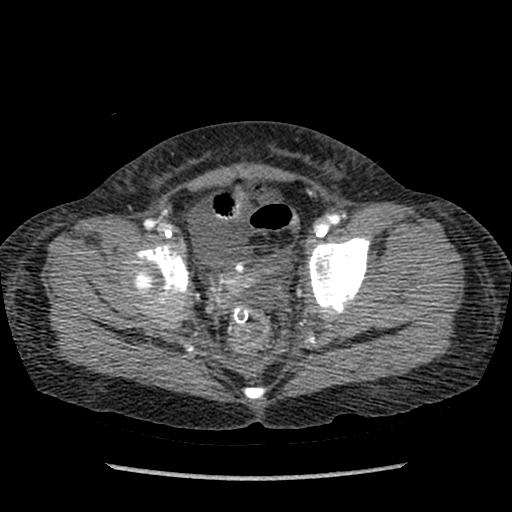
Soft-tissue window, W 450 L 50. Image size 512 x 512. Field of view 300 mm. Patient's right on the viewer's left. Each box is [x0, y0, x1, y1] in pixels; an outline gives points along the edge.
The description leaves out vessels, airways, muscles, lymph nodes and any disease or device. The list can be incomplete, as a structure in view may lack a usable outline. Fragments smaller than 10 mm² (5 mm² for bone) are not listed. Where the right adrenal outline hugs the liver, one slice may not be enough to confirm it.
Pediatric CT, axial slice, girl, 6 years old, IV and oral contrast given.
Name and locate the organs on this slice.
Large intestine at outline 271,203 286,203 290,206 293,213 290,223 283,229 275,231 256,231 249,224 249,218 251,214 258,207. Urinary bladder: outline 243,253 247,254 251,258 252,264 246,273 237,273 232,269 231,262 237,255. Rectum at outline 239,306 247,306 255,310 263,317 267,324 267,338 255,349 235,349 228,341 227,325 233,311. Uterus and cervix: outline 238,275 248,277 249,284 247,289 220,310 212,313 208,312 205,308 205,302 211,286 221,277. Right femoral head at outline 138,270 144,270 150,276 149,286 142,290 136,288 133,281 133,276 135,272. Other bones: outline 157,247 166,248 172,255 178,256 182,260 187,272 187,284 183,290 168,289 166,287 166,279 160,266 153,260 140,255 140,253 144,250 154,250; [246, 388, 262, 397]; outline 353,238 362,238 368,244 365,272 361,283 355,294 344,303 340,311 332,307 322,306 316,300 310,275 310,263 314,252 320,246 339,245. The skin surface is at outline 249,120 303,126 350,146 403,185 461,207 492,235 510,257 510,298 491,355 480,377 469,389 450,399 388,417 343,415 322,425 302,429 250,425 228,431 206,431 92,411 56,399 36,385 22,359 1,299 1,240 32,216 89,193 119,168 172,136 203,126.